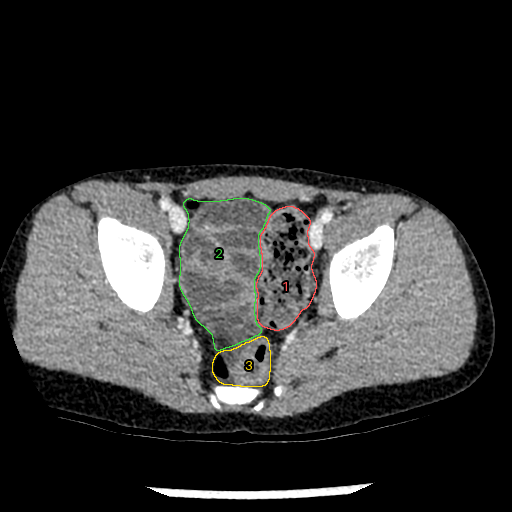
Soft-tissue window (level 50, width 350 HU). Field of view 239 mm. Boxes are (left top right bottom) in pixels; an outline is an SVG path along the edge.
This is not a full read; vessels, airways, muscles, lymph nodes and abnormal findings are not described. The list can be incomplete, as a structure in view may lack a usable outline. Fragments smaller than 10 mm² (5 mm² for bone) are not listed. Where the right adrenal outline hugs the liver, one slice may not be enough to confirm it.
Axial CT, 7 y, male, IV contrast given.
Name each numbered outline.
1: large intestine
2: small intestine
3: rectum
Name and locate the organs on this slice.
- Small intestine: outline M188 198L198 201L248 198L270 209L258 235L260 268L254 279V314L261 332L220 350L214 348L212 335L195 319L179 286V245L189 221L183 202Z
- Large intestine: outline M285 206L298 208L310 220L307 235L314 252L311 268L316 288L309 305L295 320L283 329L274 330L262 326L257 319L256 282L262 270L260 235L270 215Z
- Rectum: (212 336 270 386)
- Skeleton: outline M105 217L151 235L162 249L164 278L161 291L153 306L145 312L124 303L107 280L98 246V225Z; (212 398 219 407); (215 386 257 404); (256 404 261 409); (275 386 282 395); outline M382 225H387L393 230L394 239L392 264L386 282L367 309L354 318H343L337 312L332 298L329 283L331 261L334 255L347 245L367 237Z
- Outer skin contour: outline M193 164H258L319 170L392 184L433 204L453 222L467 241L489 290L494 313V340L478 377L460 393L425 407L350 427L303 435H194L151 431L76 415L55 407L32 378L2 304V254L30 210L65 186L109 171Z